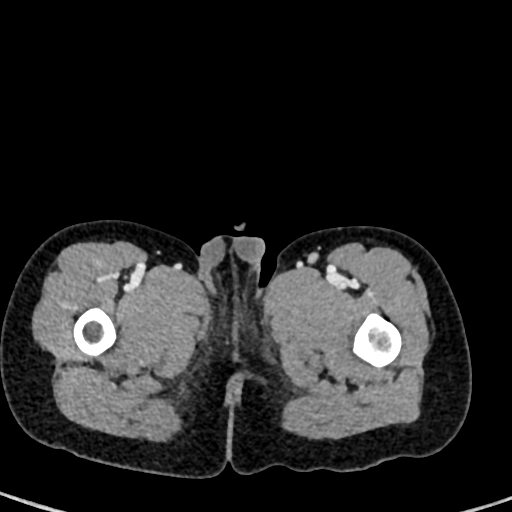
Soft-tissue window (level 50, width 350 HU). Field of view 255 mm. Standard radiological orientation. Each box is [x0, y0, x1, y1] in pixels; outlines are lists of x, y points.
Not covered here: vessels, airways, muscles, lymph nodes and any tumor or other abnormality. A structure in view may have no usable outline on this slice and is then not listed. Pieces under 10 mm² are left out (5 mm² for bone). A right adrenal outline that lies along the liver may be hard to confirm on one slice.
Pediatric CT, axial slice, male, 5 years old, contrast given.
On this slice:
- Gonads (testes): [201, 236, 225, 266]; [234, 237, 265, 262]
- Bones: [73, 308, 115, 355]; [353, 313, 401, 367]
- Skin surface: outline 105,219 150,226 190,244 244,232 262,237 270,254 301,236 340,226 377,226 409,236 438,263 453,292 465,328 471,362 471,396 461,427 447,445 432,455 399,459 364,471 302,472 273,468 252,474 228,471 198,481 150,477 101,467 40,445 22,429 1,395 1,313 22,268 46,239 73,224